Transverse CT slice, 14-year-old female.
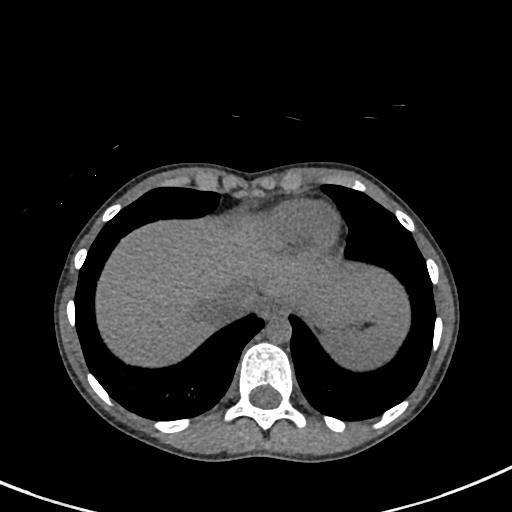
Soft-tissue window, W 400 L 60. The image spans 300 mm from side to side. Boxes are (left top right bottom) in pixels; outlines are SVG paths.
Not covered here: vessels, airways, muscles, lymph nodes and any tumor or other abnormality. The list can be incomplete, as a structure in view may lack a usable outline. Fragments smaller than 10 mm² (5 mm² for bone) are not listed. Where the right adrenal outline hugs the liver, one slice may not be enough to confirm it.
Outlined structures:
| Structure | Location |
|---|---|
| Right lung | outline M157 188L214 192L219 198L217 204L202 215L160 217L134 227L119 238L103 262L93 290V319L99 343L124 366L161 370L177 366L217 332L247 316L253 315L263 322V326L242 348L231 380L217 402L196 415L178 419L145 417L117 401L90 370L76 328L74 299L80 269L90 247L107 222Z |
| Liver | outline M215 216L239 218L265 244L295 262L314 265L343 256L347 261L381 268L391 274L404 289L410 307L409 328L393 356L388 358L392 350L393 327L387 322L347 319L328 329H319L283 303L265 301L216 329L175 363L144 367L122 360L105 343L96 320V289L110 255L128 234L147 224Z |
| Heart | outline M297 191L314 192L328 199L343 222L344 232L339 247L328 257L316 262L301 261L283 253L243 219V213L251 203Z |
| Spinal canal | (250 385 279 408) |
| Esophagus | (261 303 285 318) |
| Left lung | outline M327 184L361 192L390 212L411 235L425 261L431 283L435 311L431 348L415 386L398 403L362 419L327 415L308 400L298 382L292 358L291 317L307 327L323 353L338 368L350 374H371L386 367L404 345L412 329V302L406 284L388 268L347 254L350 228L336 202L323 190Z |
| Spleen | (321 324 392 370) |
| Stomach | (327 321 364 334) |
| Bones | (67 301 74 325); (74 249 86 268); (88 374 110 404); (102 205 119 221); (155 419 188 432); outline M262 343L277 347L287 358L291 373V391L287 400L304 418L305 424L301 427L288 417L278 418L266 428H263L249 415H238L231 419L225 418L228 410L241 399L240 374L244 356L253 346Z with a hole M267 382L282 395L281 403L274 409L264 410L254 407L248 401L250 390Z; (324 416 344 432); (354 181 364 189); outline M402 402H407V405L405 409L397 417L381 427L374 426L382 419L385 412Z; (396 211 413 230); (427 259 438 283); (433 318 442 349) |
| Skin surface | outline M185 162L217 164L248 172L301 162L347 164L384 184L420 220L450 268L457 291L459 323L453 353L443 378L428 402L412 419L378 443L340 459L302 462L247 457L202 461L169 453L128 435L104 419L86 401L66 370L54 324L56 290L69 252L88 222L122 186L149 170Z |